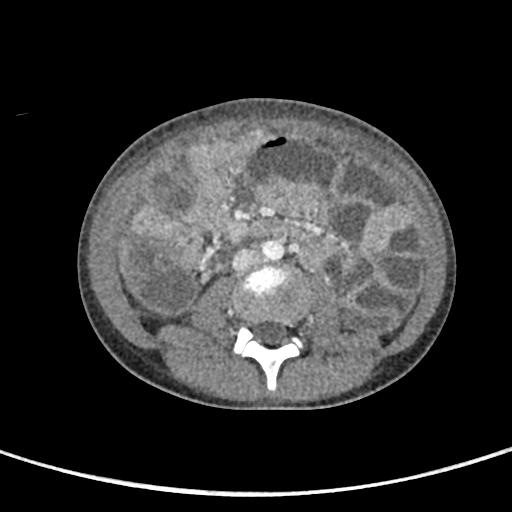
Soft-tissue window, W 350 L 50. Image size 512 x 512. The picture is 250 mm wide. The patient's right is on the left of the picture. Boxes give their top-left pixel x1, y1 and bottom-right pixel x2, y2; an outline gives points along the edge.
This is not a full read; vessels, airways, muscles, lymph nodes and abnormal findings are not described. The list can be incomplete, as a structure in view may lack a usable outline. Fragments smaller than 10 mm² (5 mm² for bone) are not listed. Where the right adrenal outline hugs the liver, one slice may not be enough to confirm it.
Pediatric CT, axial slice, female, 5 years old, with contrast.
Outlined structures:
| Label | Position |
|---|---|
| Small intestine | outline [254, 130, 295, 134, 350, 150, 373, 165, 400, 193, 417, 220, 424, 260, 419, 292, 406, 315, 391, 305, 369, 308, 341, 306, 330, 286, 301, 263, 298, 257, 301, 245, 296, 240, 282, 234, 252, 237, 249, 230, 254, 220, 275, 219, 333, 239, 344, 250, 351, 248, 331, 230, 317, 223, 282, 215, 273, 207, 261, 204, 256, 198, 256, 186, 245, 177, 245, 168, 235, 162, 227, 164, 222, 176, 226, 199, 219, 207, 228, 218, 228, 226, 220, 233, 205, 231, 199, 236, 202, 257, 198, 265, 190, 251, 181, 244, 161, 235, 130, 228, 146, 173, 158, 160, 200, 142] |
| Large intestine | outline [130, 232, 152, 234, 177, 244, 190, 255, 197, 292, 192, 305, 183, 315, 172, 319, 154, 317, 128, 290, 120, 269, 118, 250, 121, 238]; outline [386, 307, 395, 309, 402, 318, 400, 326, 395, 331, 388, 334, 371, 334, 357, 331, 347, 326, 343, 320, 343, 312, 348, 309, 370, 310] |
| Skeleton | outline [242, 329, 245, 329, 249, 332, 251, 339, 254, 342, 269, 350, 275, 350, 287, 344, 293, 344, 296, 346, 298, 350, 297, 354, 292, 357, 286, 358, 279, 365, 275, 377, 275, 386, 273, 388, 270, 388, 268, 386, 267, 376, 261, 364, 255, 358, 248, 355, 243, 355, 235, 350, 234, 348, 238, 334]; outline [264, 269, 276, 270, 281, 275, 281, 280, 267, 289, 258, 292, 248, 286, 248, 280, 253, 273] |
| Outer skin contour | outline [249, 97, 311, 102, 346, 112, 375, 126, 401, 145, 418, 163, 434, 186, 447, 214, 455, 247, 456, 271, 453, 298, 443, 326, 414, 367, 393, 383, 361, 399, 320, 409, 287, 410, 227, 409, 188, 401, 146, 383, 124, 368, 102, 344, 84, 309, 77, 271, 80, 229, 88, 204, 112, 163, 138, 137, 171, 118, 205, 106] |